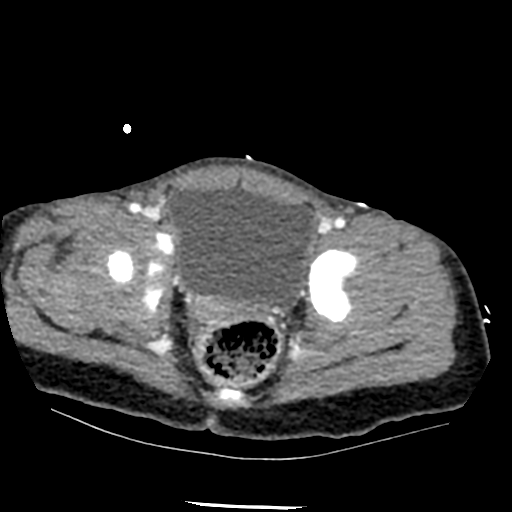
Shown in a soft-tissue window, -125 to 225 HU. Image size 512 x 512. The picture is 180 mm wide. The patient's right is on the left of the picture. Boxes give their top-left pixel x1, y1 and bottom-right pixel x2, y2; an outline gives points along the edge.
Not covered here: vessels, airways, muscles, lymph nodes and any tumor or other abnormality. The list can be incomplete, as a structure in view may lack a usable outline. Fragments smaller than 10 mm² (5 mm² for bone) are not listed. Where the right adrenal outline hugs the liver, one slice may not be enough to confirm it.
Transverse CT slice, female, younger than 2 years, contrast-enhanced.
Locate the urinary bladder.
Outline [188, 186, 252, 189, 295, 200, 314, 212, 316, 225, 305, 277, 299, 296, 291, 307, 276, 309, 260, 303, 202, 296, 183, 285, 179, 267, 179, 236, 168, 199, 176, 190].
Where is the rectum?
Outline [243, 314, 259, 315, 270, 321, 281, 333, 282, 346, 273, 370, 263, 381, 249, 388, 235, 389, 205, 379, 197, 368, 194, 349, 198, 339, 210, 326].
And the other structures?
Right femoral head: x1=107 y1=251 x2=133 y2=282
Other bones: x1=144 y1=289 x2=161 y2=310; x1=148 y1=263 x2=162 y2=275; x1=156 y1=233 x2=172 y2=253; x1=220 y1=389 x2=240 y2=399; x1=309 y1=250 x2=356 y2=321
Skin surface: outline [211, 156, 246, 157, 273, 164, 328, 192, 415, 224, 444, 241, 469, 275, 487, 336, 485, 363, 466, 397, 447, 411, 400, 421, 354, 437, 258, 441, 179, 429, 78, 403, 43, 388, 26, 366, 1, 310, 4, 304, 0, 272, 1, 216, 34, 202, 124, 186, 179, 164]